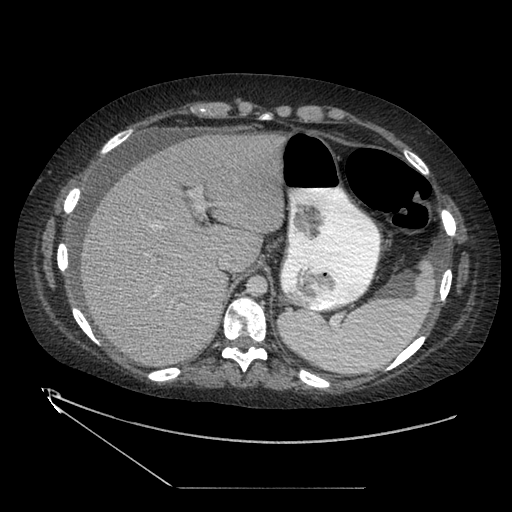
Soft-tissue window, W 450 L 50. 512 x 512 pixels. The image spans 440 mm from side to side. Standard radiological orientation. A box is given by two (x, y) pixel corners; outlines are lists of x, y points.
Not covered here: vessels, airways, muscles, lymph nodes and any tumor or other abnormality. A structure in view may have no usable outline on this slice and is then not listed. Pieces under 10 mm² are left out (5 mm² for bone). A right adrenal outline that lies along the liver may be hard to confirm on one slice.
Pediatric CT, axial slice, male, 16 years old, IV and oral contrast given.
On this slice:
Liver: outline (208, 134) (281, 134) (285, 137) (281, 152) (283, 219) (275, 230) (262, 238) (259, 253) (247, 268) (227, 274) (225, 303) (207, 345) (178, 363) (143, 365) (118, 349) (89, 314) (79, 271) (84, 233) (99, 202) (130, 168) (175, 142)
Spinal canal: (234, 335)-(253, 351)
Spleen: outline (424, 264) (429, 265) (435, 278) (429, 309) (405, 347) (376, 371) (363, 374) (325, 371) (292, 351) (278, 333) (276, 318) (284, 311) (315, 311) (330, 328) (336, 329) (351, 312) (369, 302) (383, 298) (409, 299) (415, 293) (415, 280)
Stomach: outline (298, 132) (319, 136) (331, 147) (337, 158) (339, 180) (347, 196) (367, 212) (382, 231) (379, 259) (368, 287) (352, 301) (330, 310) (296, 305) (285, 295) (279, 281) (288, 238) (288, 191) (283, 176) (285, 146) (289, 137)
Large intestine: outline (359, 146) (390, 152) (430, 181) (432, 209) (429, 223) (424, 229) (416, 233) (400, 231) (352, 195) (343, 178) (342, 162) (352, 148)
Skeleton: (57, 244)-(68, 270); (63, 188)-(80, 213); outline (74, 308) (78, 309) (83, 314) (91, 328) (94, 337) (99, 341) (99, 344) (91, 339) (76, 321) (72, 311); outline (128, 130) (131, 130) (131, 132) (122, 142) (105, 153) (102, 153) (102, 149) (104, 146) (113, 137) (122, 132) (126, 133); (148, 367)-(180, 381); outline (252, 346) (255, 348) (263, 348) (266, 352) (267, 357) (265, 359) (253, 359) (249, 363) (245, 371) (242, 370) (240, 365) (234, 359) (230, 357) (226, 358) (222, 355) (222, 351) (226, 347) (235, 347) (240, 352) (245, 353); (224, 297)-(265, 341); (261, 114)-(270, 119); outline (303, 369) (324, 379) (329, 384) (325, 388) (319, 388) (308, 385) (303, 382) (299, 376) (299, 373); outline (420, 336) (424, 337) (423, 343) (408, 358) (395, 367) (391, 369) (386, 369) (404, 349); outline (405, 150) (417, 156) (423, 162) (428, 172) (425, 174) (414, 166) (405, 156); (439, 270)-(451, 300); (441, 210)-(456, 235)
Outer skin contour: outline (230, 72) (311, 78) (371, 94) (418, 118) (463, 164) (483, 196) (495, 225) (501, 256) (501, 281) (495, 314) (485, 341) (462, 369) (420, 391) (386, 401) (332, 409) (269, 411) (135, 393) (68, 367) (40, 345) (20, 304) (14, 274) (14, 243) (20, 213) (45, 165) (79, 124) (117, 98) (162, 82)